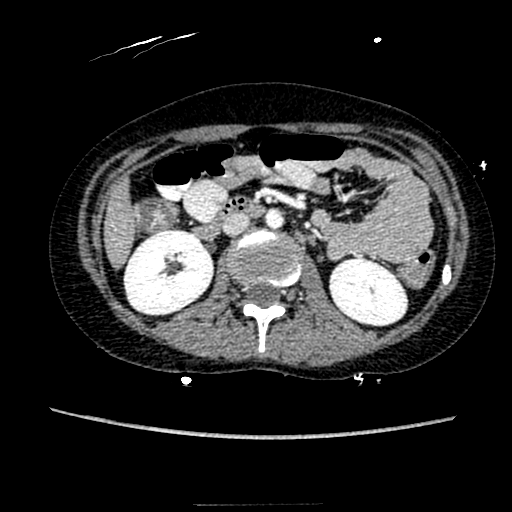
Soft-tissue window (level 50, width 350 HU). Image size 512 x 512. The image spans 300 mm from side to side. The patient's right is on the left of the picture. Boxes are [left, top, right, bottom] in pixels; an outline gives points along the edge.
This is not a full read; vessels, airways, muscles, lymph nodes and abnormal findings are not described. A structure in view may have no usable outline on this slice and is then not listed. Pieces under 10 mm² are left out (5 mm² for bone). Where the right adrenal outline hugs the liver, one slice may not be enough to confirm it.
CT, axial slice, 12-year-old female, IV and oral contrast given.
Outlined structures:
The liver is at [103, 176, 135, 269]. The duodenum is at outline 234,196 245,196 256,200 264,207 265,210 263,214 260,217 254,217 241,212 232,213 224,220 219,232 216,235 210,238 199,237 195,233 194,228 197,226 209,225 215,219 222,205. The small intestine is at outline 276,133 335,136 343,139 349,148 367,147 409,167 429,190 433,232 427,246 417,256 400,263 359,254 334,259 328,256 320,229 311,220 312,214 322,209 333,221 357,221 369,215 388,193 390,183 387,179 371,177 359,166 351,172 331,168 321,173 330,182 329,195 271,184 266,177 254,181 229,191 207,223 193,219 181,198 164,198 152,181 153,163 166,154 206,143 224,142 233,147 235,155 254,155 259,152 261,140. Large intestine: [134, 198, 177, 233]; outline 426,250 431,251 435,257 433,267 426,279 420,285 414,287 403,284 396,273 396,269 412,262. Right kidney at outline 166,230 184,230 195,236 211,259 212,275 201,294 187,305 166,314 148,315 135,309 128,301 124,289 124,272 136,248 149,237. The left kidney is at outline 351,258 376,263 396,278 407,298 407,305 401,317 384,325 372,325 350,317 338,307 330,292 330,276 337,265. Bones at [240, 232, 274, 245]; outline 247,304 253,304 262,309 275,305 282,307 284,310 281,315 272,318 268,322 265,331 263,350 259,349 260,339 258,322 253,316 247,315 244,312 244,307; [284, 273, 298, 285]; [442, 267, 450, 282]. Skin surface at outline 242,82 309,84 394,106 436,130 471,169 491,218 495,267 479,314 440,355 401,373 380,375 366,372 342,381 316,381 255,370 210,375 174,373 145,369 109,355 70,318 54,287 48,257 52,214 70,173 93,146 123,124 190,94.